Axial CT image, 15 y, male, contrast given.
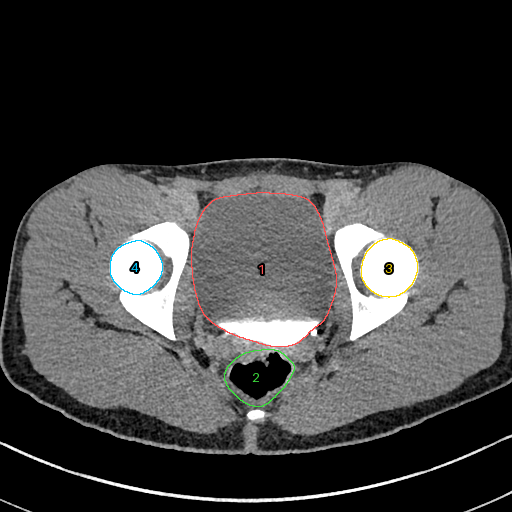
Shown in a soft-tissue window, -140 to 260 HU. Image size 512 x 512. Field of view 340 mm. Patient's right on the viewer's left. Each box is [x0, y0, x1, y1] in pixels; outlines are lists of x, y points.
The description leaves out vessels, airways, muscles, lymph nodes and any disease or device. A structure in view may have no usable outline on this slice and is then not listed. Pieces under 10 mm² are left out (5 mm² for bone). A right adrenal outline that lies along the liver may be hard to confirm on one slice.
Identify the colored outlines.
1: bladder
2: rectum
3: head of the left femur
4: head of the right femur
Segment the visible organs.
[{"structure": "head of the right femur", "location": ["[110, 240, 162, 294]"]},
{"structure": "bladder", "location": ["outline 256,192 285,193 308,199 323,223 335,268 335,293 324,320 299,342 288,346 265,345 218,327 203,314 194,290 191,247 202,211 216,198"]},
{"structure": "rectum", "location": ["outline 261,349 280,351 293,363 294,370 285,386 275,397 262,406 253,406 240,400 228,388 224,380 224,373 227,366 239,355"]},
{"structure": "head of the left femur", "location": ["outline 387,238 398,240 410,247 417,261 417,272 412,284 399,295 389,297 381,296 371,291 361,277 361,265 366,251 377,241"]},
{"structure": "remaining bones", "location": ["outline 166,221 174,222 181,228 187,234 189,242 186,261 174,296 172,326 175,339 172,340 132,315 119,299 122,291 132,295 151,293 161,290 169,281 173,271 172,259 155,243 130,238 153,225", "[247, 410, 264, 419]", "outline 354,223 361,223 384,236 375,242 367,243 352,258 352,278 356,289 366,297 373,296 376,298 396,297 406,291 408,294 405,304 396,314 352,340 350,334 353,316 350,292 335,250 334,239 335,233 339,229"]},
{"structure": "body surface (skin)", "location": ["outline 236,158 295,158 329,165 413,162 435,168 481,193 495,207 510,234 510,385 418,425 365,443 288,455 209,455 152,447 91,429 40,404 1,373 1,303 8,283 14,239 25,213 42,194 79,172 105,164 173,166"]}]